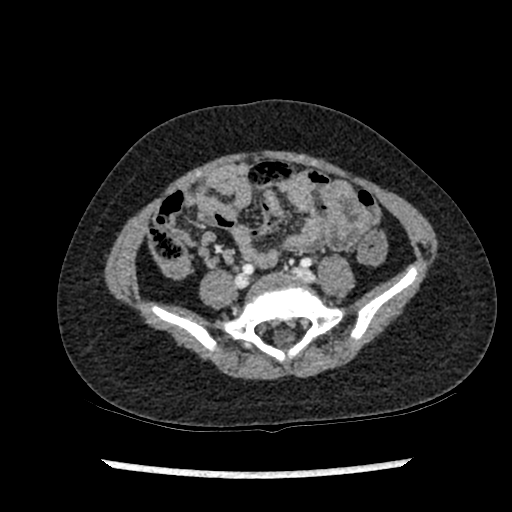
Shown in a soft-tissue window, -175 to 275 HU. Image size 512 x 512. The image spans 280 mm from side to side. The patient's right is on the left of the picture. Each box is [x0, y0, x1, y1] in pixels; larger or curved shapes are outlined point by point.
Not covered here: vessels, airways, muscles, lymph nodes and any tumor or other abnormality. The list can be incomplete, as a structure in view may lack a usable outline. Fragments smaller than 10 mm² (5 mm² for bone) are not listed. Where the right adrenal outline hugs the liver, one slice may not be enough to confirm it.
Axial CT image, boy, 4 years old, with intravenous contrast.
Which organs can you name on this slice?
Small intestine and large intestine.
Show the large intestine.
At [146, 226, 190, 279]; [356, 228, 388, 266].
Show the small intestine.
Outline 261,160 281,160 321,170 369,191 381,211 379,224 365,231 351,251 335,251 327,246 313,252 283,250 273,267 260,269 241,256 227,229 198,221 194,204 183,208 174,224 197,244 194,247 185,244 164,226 153,223 156,206 172,190 228,164.
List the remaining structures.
- Skeleton: outline 154,306 161,308 181,318 188,319 201,326 215,342 213,349 207,348 186,329 162,319 152,310; outline 288,288 301,288 309,292 326,308 339,310 342,313 340,319 323,333 313,337 292,356 288,353 302,340 312,326 310,319 302,316 293,316 288,319 276,317 256,324 253,329 254,333 266,345 283,352 282,360 263,351 252,341 237,339 226,331 224,325 238,319 245,307 258,296; outline 413,267 416,271 416,275 413,281 385,301 376,310 367,325 365,331 360,337 357,339 353,337 351,334 356,326 359,311 365,305 396,284
- Outer skin contour: outline 270,99 317,104 355,118 405,154 453,200 483,247 495,285 495,323 485,353 475,368 448,392 425,403 382,415 280,425 192,427 153,421 123,411 103,400 85,383 72,365 61,338 57,315 58,283 76,227 109,172 137,140 156,126 201,108